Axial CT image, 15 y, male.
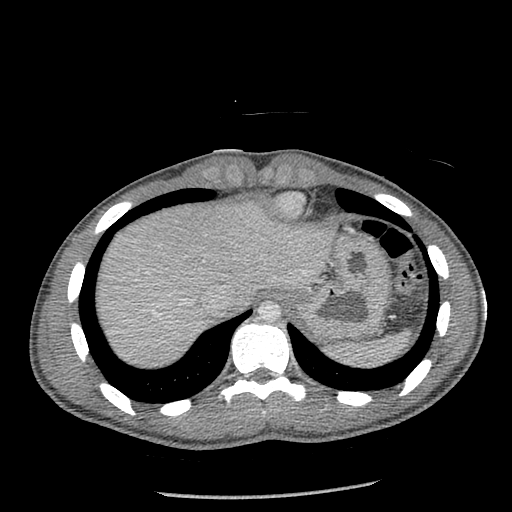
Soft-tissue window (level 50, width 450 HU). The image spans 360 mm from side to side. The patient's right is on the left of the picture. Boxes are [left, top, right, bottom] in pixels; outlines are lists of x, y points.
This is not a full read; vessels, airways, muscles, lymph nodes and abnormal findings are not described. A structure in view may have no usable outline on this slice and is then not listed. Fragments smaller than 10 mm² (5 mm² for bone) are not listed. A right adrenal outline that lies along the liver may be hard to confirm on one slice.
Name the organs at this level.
Right lung, liver, vertebral canal, esophagus, heart, left lung, stomach, spleen and large bowel.
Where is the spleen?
Outline 405,330 410,330 412,332 411,340 406,347 395,357 375,365 354,365 347,363 330,355 323,347 334,344 355,344 378,340.
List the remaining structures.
- Right lung: outline 187,188 203,188 213,194 208,199 175,203 140,215 111,236 101,254 93,287 97,325 118,360 137,370 162,370 181,360 208,330 237,316 246,316 231,334 222,368 204,387 182,399 163,403 140,401 115,387 90,352 80,319 80,292 92,254 115,222 153,198
- Liver: outline 222,200 253,202 272,221 290,228 331,226 332,243 323,270 315,279 301,285 253,285 246,308 201,331 188,349 167,365 141,368 124,361 108,343 95,308 97,275 110,241 126,225 154,212
- Vertebral canal: [250, 369, 272, 383]
- Esophagus: [252, 286, 276, 300]
- Heart: [264, 187, 334, 226]
- Left lung: outline 429,266 437,277 439,296 433,335 423,356 400,381 375,389 339,389 315,379 302,368 294,354 288,332 289,326 297,330 325,357 348,368 373,370 404,357 418,341 428,315; outline 340,188 356,192 378,202 382,206 384,206 388,210 392,211 402,218 407,227 404,228 387,219 378,217 376,215 368,215 366,213 359,213 357,211 346,210 338,202 336,198 336,191
- Stomach: outline 341,234 355,234 375,243 388,260 392,283 385,317 373,335 331,341 315,336 306,328 298,311 298,302 332,277 333,251
- Large bowel: outline 361,218 374,218 386,222 401,230 412,241 415,248 418,277 415,288 409,296 399,297 396,294 394,265 387,253 376,241 363,235 358,230 355,222
- Bone: [68, 264, 83, 300]; [71, 324, 87, 359]; outline 123,202 126,202 129,205 129,208 106,228 101,231 96,231 96,226 101,217 111,207; outline 103,384 108,384 123,394 128,399 133,413 127,413 113,404 103,394 100,388; [161, 400, 189, 416]; outline 279,376 286,378 292,384 301,385 305,391 303,397 299,400 296,400 291,394 277,389 264,398 260,398 251,392 245,391 241,393 235,393 229,399 227,399 222,392 223,390 232,386 239,380 254,381 259,384 265,384; [232, 324, 290, 373]; [338, 392, 370, 405]; outline 379,194 387,194 398,199 407,206 410,212 409,214 401,214 390,209 377,199 376,197; outline 424,360 428,360 430,363 426,375 413,389 402,395 401,392 404,388 406,379 412,371; [428, 246, 448, 277]; [436, 302, 449, 335]
- Body surface (skin): outline 228,148 248,152 304,150 352,164 396,184 433,211 452,230 479,274 487,315 483,338 473,361 440,399 401,423 348,439 325,443 268,439 236,447 196,450 159,445 86,421 60,407 43,390 30,362 30,325 43,278 69,233 95,206 131,182 179,162